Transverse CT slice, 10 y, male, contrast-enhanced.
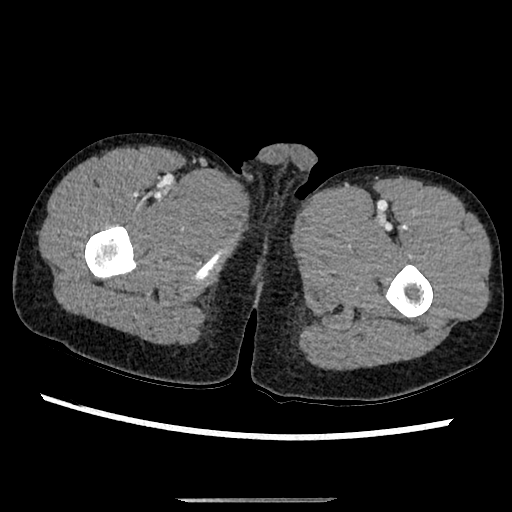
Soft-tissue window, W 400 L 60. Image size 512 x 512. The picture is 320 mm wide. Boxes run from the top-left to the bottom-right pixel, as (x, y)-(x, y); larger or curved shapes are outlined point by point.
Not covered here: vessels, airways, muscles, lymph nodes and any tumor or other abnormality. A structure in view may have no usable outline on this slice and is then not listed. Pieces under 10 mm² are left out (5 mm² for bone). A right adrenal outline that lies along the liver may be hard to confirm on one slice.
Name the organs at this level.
Gonad (testis), right proximal femur and left proximal femur.
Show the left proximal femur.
At (386, 265)-(432, 317); about 6.7 cm² on this slice.
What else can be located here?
Gonad (testis): (256, 143)-(317, 170); about 4.3 cm² on this slice
Right proximal femur: (85, 226)-(135, 278); about 8.0 cm² on this slice
Other bones: (197, 256)-(217, 278)
Outer skin contour: outline (136, 132) (174, 136) (193, 142) (214, 153) (235, 173) (246, 161) (272, 144) (295, 143) (310, 147) (318, 156) (318, 162) (313, 164) (306, 181) (296, 189) (302, 199) (332, 176) (362, 166) (409, 166) (455, 180) (483, 206) (499, 243) (503, 312) (490, 350) (473, 366) (406, 395) (380, 401) (309, 400) (276, 395) (253, 379) (251, 366) (257, 332) (255, 309) (244, 326) (236, 369) (223, 381) (209, 385) (167, 383) (125, 373) (82, 357) (34, 333) (18, 315) (12, 293) (16, 252) (34, 203) (50, 179) (79, 151) (103, 138)